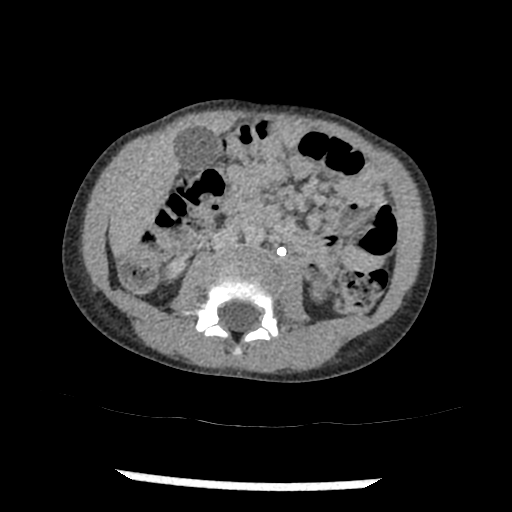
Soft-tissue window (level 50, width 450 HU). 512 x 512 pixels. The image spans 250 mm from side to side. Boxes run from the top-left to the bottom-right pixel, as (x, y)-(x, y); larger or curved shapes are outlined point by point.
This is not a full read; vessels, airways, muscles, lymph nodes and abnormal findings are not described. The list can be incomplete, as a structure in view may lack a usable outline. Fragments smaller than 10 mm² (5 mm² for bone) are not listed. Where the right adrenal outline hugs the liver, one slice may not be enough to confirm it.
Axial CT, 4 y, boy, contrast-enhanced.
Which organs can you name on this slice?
Liver, large bowel, right kidney, gallbladder, small bowel and left kidney.
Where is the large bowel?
Outline (258, 117) (273, 119) (277, 123) (276, 132) (264, 141) (246, 146) (241, 155) (227, 164) (225, 193) (215, 217) (214, 229) (203, 248) (183, 251) (166, 262) (160, 268) (158, 283) (151, 292) (137, 295) (129, 291) (120, 280) (116, 260) (137, 244) (177, 177) (185, 172) (207, 169) (220, 155) (220, 136) (241, 122); (333, 265)-(389, 315).
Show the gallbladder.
At (173, 125)-(218, 169).
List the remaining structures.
- Liver: outline (170, 136) (173, 155) (179, 166) (177, 173) (136, 243) (124, 254) (117, 256) (110, 242) (110, 219) (116, 202) (145, 159); (205, 118)-(232, 134)
- Right kidney: outline (187, 252) (193, 253) (187, 259) (184, 273) (173, 281) (163, 284) (160, 277) (162, 269) (178, 255)
- Small bowel: outline (281, 120) (325, 130) (358, 147) (377, 166) (393, 197) (398, 227) (395, 248) (382, 263) (365, 269) (346, 267) (337, 278) (335, 294) (308, 283) (290, 248) (283, 242) (270, 241) (262, 228) (246, 225) (234, 231) (225, 225) (227, 216) (221, 208) (228, 189) (229, 164) (242, 156) (248, 146) (274, 137)
- Left kidney: (308, 287)-(326, 304)
- Bone: outline (228, 280) (254, 284) (271, 299) (272, 317) (276, 321) (277, 335) (273, 336) (269, 332) (269, 339) (246, 341) (245, 337) (250, 332) (262, 326) (261, 321) (265, 310) (249, 298) (236, 296) (222, 302) (216, 309) (218, 317) (216, 324) (227, 334) (226, 336) (207, 336) (203, 331) (196, 329) (199, 319) (197, 312) (208, 301) (210, 290) (212, 287) (218, 286)
- Body surface (skin): outline (219, 99) (300, 105) (336, 114) (395, 144) (421, 170) (431, 192) (436, 217) (433, 275) (423, 305) (409, 329) (375, 361) (349, 373) (303, 382) (196, 373) (164, 365) (122, 347) (91, 324) (76, 305) (64, 276) (62, 245) (72, 203) (92, 165) (114, 141) (131, 130) (191, 104)